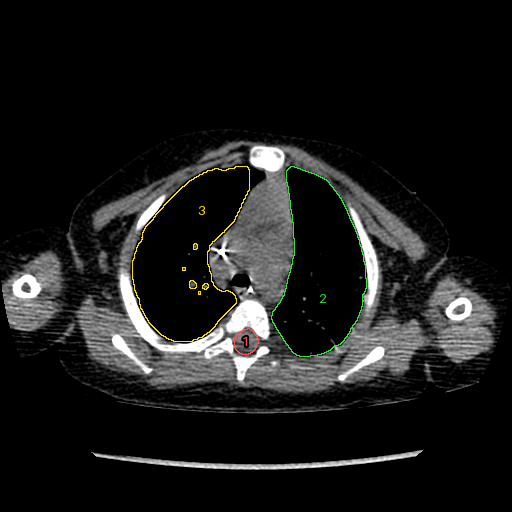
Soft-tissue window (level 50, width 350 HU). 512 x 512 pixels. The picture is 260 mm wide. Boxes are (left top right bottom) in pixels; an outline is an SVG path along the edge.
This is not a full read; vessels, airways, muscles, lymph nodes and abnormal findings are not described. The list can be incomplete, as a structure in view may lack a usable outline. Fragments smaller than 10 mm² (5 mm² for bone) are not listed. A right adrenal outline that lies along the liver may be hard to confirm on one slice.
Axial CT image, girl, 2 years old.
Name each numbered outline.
1: spinal canal
2: left lung
3: right lung
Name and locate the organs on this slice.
Spinal canal: (234 328 258 354)
Right lung: outline M235 166L248 167L249 190L234 221L209 246L207 263L213 284L222 291L232 292L236 303L202 337L192 341H173L161 335L140 308L132 279L136 247L145 226L189 180L207 170H225Z; about 33.4 cm² on this slice
Left lung: outline M290 166L314 173L333 187L355 228L365 264L366 288L357 320L340 344L310 356L293 353L271 319L272 311L284 294L294 254L286 182V170Z; about 31.4 cm² on this slice
Esophagus: (239 285 256 298)
Skeleton: (13 274 40 298); outline M115 335H118L123 340L134 357L145 367L149 368L150 371L146 372L143 369V367L133 358L113 344L112 338Z; outline M122 275L127 277L136 305L145 322L157 337L155 341L158 344L166 347L176 346L179 344H190L209 336L216 329L220 328L222 330V335L207 347L210 348L218 345L229 338L232 344L231 352L225 349L215 355L206 357L204 349L199 351H170L160 349L153 345L139 333L131 320L120 287Z; outline M162 196L163 200L158 208L142 225L138 227V221L142 214L156 200Z; (226 300 268 337); outline M262 346L267 348V352L258 356L243 372V378L240 380L238 379V368L236 366L234 359L236 357L253 358L256 356L257 351Z; (251 147 283 171); outline M377 347L383 348V355L379 359L359 367L349 373L343 379L339 378L341 375L355 367L371 351Z; outline M352 210L355 213L361 225V228L369 241L375 255L377 266V282L375 293L370 304H368L370 288L366 256L358 229L352 216Z; (446 297 471 320)
Outer skin contour: outline M210 129L253 130L338 144L374 160L416 194L439 218L455 250L490 265L510 286L509 301L495 344L478 378L461 388L432 389L405 401L334 410L288 413L189 411L119 401L76 380L52 353L23 351L16 342L1 302V240L28 230L63 223L93 188L137 155L174 136Z